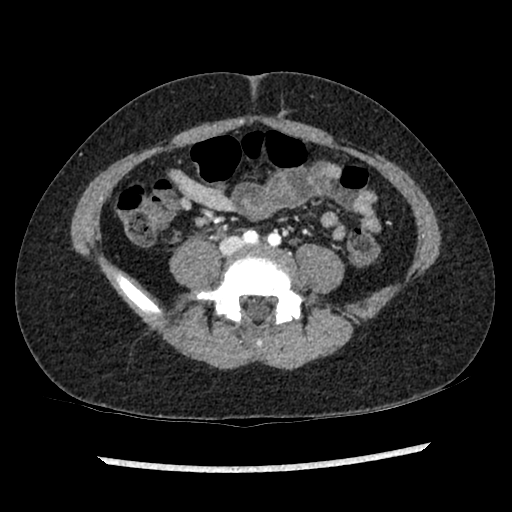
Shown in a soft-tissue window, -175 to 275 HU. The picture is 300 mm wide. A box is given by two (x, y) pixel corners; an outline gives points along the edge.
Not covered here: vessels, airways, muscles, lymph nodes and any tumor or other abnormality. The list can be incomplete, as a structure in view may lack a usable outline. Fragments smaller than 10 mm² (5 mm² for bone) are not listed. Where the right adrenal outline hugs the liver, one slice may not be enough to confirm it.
Pediatric CT, axial slice, 9-year-old female, contrast-enhanced.
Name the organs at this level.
Small intestine and large intestine.
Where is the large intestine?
Outline (160, 178) (167, 178) (175, 188) (177, 213) (156, 235) (154, 243) (148, 246) (140, 246) (126, 232) (116, 211) (115, 201) (126, 186) (138, 185) (147, 192); outline (252, 129) (274, 129) (301, 140) (307, 149) (306, 161) (298, 167) (278, 169) (265, 162) (244, 157) (227, 181) (208, 183) (200, 178) (188, 154) (194, 143) (208, 136) (226, 132) (240, 138); outline (355, 226) (362, 228) (370, 233) (379, 245) (378, 255) (374, 260) (366, 265) (354, 266) (347, 256) (347, 239) (351, 230).
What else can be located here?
- Small intestine: outline (319, 161) (362, 166) (368, 171) (368, 185) (377, 196) (372, 207) (382, 225) (379, 235) (361, 225) (360, 214) (319, 195) (298, 207) (280, 209) (258, 221) (197, 202) (184, 210) (179, 203) (180, 191) (167, 174) (169, 169) (176, 169) (205, 186) (224, 184) (226, 194) (230, 196) (239, 182) (262, 184) (274, 172) (307, 169); outline (328, 211) (334, 212) (337, 218) (345, 226) (345, 232) (341, 239) (334, 240) (332, 238) (334, 228) (332, 226) (325, 226) (321, 222) (321, 215)
- Bones: outline (118, 276) (122, 276) (130, 282) (149, 299) (157, 307) (159, 311) (147, 312) (141, 309) (125, 294) (120, 287) (117, 280); outline (248, 256) (269, 260) (287, 275) (290, 281) (289, 289) (301, 299) (299, 317) (276, 323) (278, 298) (274, 295) (241, 295) (239, 297) (241, 314) (239, 321) (230, 319) (223, 313) (219, 314) (213, 299) (197, 297) (200, 292) (216, 290) (222, 284) (229, 267)
- Skin surface: outline (211, 72) (298, 72) (343, 84) (393, 114) (446, 171) (481, 228) (489, 249) (495, 283) (493, 312) (482, 344) (465, 369) (447, 386) (403, 405) (356, 415) (318, 419) (163, 421) (133, 417) (75, 399) (43, 371) (22, 334) (14, 296) (22, 241) (41, 197) (74, 152) (121, 107) (167, 82)